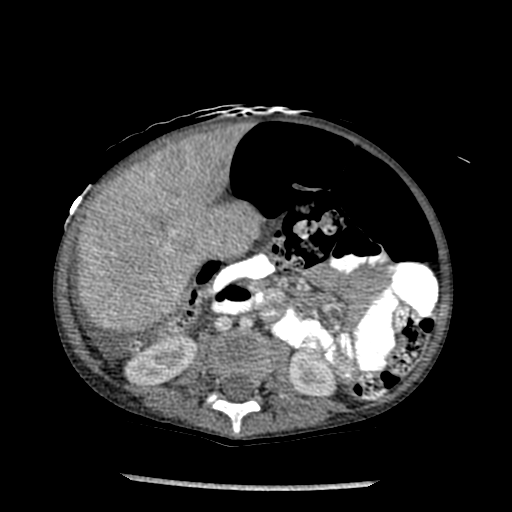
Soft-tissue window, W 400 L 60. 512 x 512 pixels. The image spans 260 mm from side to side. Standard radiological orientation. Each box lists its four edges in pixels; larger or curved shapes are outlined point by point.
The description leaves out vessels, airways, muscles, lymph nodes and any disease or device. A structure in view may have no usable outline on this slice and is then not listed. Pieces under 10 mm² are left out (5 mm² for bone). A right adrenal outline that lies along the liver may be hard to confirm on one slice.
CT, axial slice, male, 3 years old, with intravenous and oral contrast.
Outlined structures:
The liver is at outline (248, 121) (257, 123) (240, 138) (234, 149) (227, 186) (231, 196) (255, 207) (262, 216) (261, 228) (253, 245) (235, 260) (202, 261) (175, 308) (148, 327) (119, 329) (92, 319) (78, 295) (76, 254) (82, 226) (99, 191) (125, 170) (166, 146) (199, 132); 62.1 cm². Duodenum: outline (237, 282) (249, 283) (256, 288) (260, 288) (269, 293) (274, 303) (271, 312) (260, 317) (250, 313) (241, 313) (238, 315) (215, 313) (210, 307) (215, 295) (222, 289); 4.4 cm². Small intestine at outline (261, 253) (283, 275) (304, 272) (346, 255) (369, 258) (383, 253) (396, 264) (421, 264) (432, 272) (437, 281) (435, 305) (428, 312) (401, 307) (394, 318) (391, 349) (383, 363) (368, 371) (347, 368) (337, 375) (332, 363) (320, 352) (296, 349) (270, 331) (263, 319) (276, 310) (278, 303) (270, 291) (245, 279) (233, 278) (219, 285) (210, 295) (210, 288) (223, 268); 38.4 cm². Large intestine: outline (212, 259) (219, 260) (222, 262) (222, 265) (207, 286) (199, 318) (185, 331) (178, 334) (169, 334) (167, 332) (165, 321) (179, 308) (197, 269) (204, 262); outline (266, 120) (300, 122) (330, 130) (359, 143) (386, 161) (410, 187) (425, 212) (438, 248) (441, 277) (437, 277) (427, 262) (395, 261) (382, 249) (372, 255) (350, 253) (332, 256) (301, 271) (279, 271) (264, 248) (265, 219) (262, 210) (231, 190) (236, 150) (243, 138); outline (404, 308) (436, 317) (437, 326) (429, 345) (415, 366) (393, 389) (374, 398) (354, 397) (347, 389) (346, 372) (348, 370) (359, 373) (375, 372) (383, 366) (394, 349) (396, 321); 69.1 cm². Right kidney: outline (177, 335) (190, 337) (196, 347) (191, 363) (184, 370) (171, 379) (152, 385) (132, 383) (127, 379) (124, 369) (133, 356) (160, 340); 6.4 cm². The left kidney is at outline (299, 351) (308, 351) (317, 354) (325, 359) (329, 364) (335, 381) (335, 389) (330, 394) (325, 396) (313, 396) (298, 391) (292, 385) (288, 376) (289, 366) (292, 357); 4.4 cm². Bones: outline (213, 396) (216, 400) (224, 400) (232, 404) (243, 404) (249, 401) (254, 401) (260, 408) (257, 411) (249, 411) (244, 414) (239, 420) (239, 430) (236, 432) (233, 428) (233, 420) (225, 412) (213, 407) (213, 404) (215, 402) (214, 400) (209, 401). Skin surface at outline (235, 106) (292, 110) (353, 136) (377, 153) (412, 188) (435, 223) (453, 279) (447, 332) (424, 379) (407, 396) (379, 415) (349, 425) (297, 435) (227, 439) (147, 419) (116, 406) (83, 380) (66, 355) (54, 316) (52, 281) (66, 218) (77, 197) (110, 167) (148, 140) (211, 112).